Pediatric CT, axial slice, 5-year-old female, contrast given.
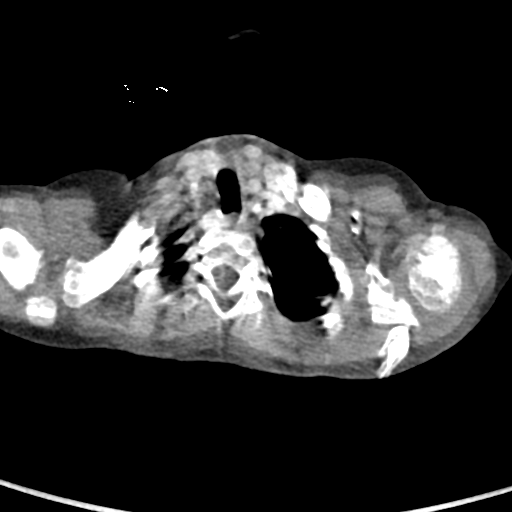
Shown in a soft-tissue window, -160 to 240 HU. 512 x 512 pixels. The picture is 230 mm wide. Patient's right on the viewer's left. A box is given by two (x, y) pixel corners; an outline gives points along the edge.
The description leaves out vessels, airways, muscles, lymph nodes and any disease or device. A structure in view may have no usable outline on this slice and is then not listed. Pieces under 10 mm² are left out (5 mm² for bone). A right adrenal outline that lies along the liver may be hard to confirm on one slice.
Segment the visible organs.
The right lung is at (166, 247)-(182, 261); (220, 171)-(239, 210); 1.2 cm². Left lung: outline (286, 218) (290, 218) (296, 228) (313, 235) (313, 243) (325, 257) (333, 279) (324, 293) (311, 297) (320, 312) (307, 317) (292, 315) (283, 309) (275, 291) (274, 274) (266, 258) (264, 238) (270, 232) (283, 229); 8.9 cm². The bones are at (0, 228)-(40, 289); (26, 297)-(54, 318); outline (133, 219) (144, 229) (153, 227) (153, 233) (139, 245) (138, 249) (141, 252) (151, 245) (155, 238) (156, 256) (143, 266) (138, 260) (109, 288) (77, 305) (78, 297) (64, 289) (65, 275) (70, 270) (79, 273) (82, 269) (76, 263) (89, 262) (106, 251); (134, 268)-(157, 298); outline (216, 210) (219, 210) (223, 216) (222, 221) (225, 224) (220, 228) (223, 231) (235, 232) (249, 238) (243, 242) (243, 245) (246, 248) (251, 248) (250, 254) (259, 260) (259, 265) (264, 270) (258, 269) (257, 276) (262, 282) (269, 285) (271, 294) (260, 289) (256, 291) (257, 298) (262, 305) (259, 312) (261, 317) (257, 326) (257, 315) (255, 313) (222, 318) (199, 292) (198, 284) (206, 286) (217, 306) (222, 312) (226, 313) (243, 294) (242, 291) (228, 293) (240, 278) (236, 266) (241, 269) (250, 261) (225, 242) (205, 253) (197, 252) (194, 257) (188, 258) (186, 254) (188, 251) (198, 245) (207, 231) (201, 221) (204, 216) (210, 214) (213, 219) (215, 218); outline (223, 251) (228, 252) (230, 254) (231, 262) (229, 264) (224, 263) (221, 265) (215, 265) (210, 270) (210, 273) (215, 284) (215, 289) (211, 286) (209, 281) (193, 266) (196, 263) (201, 262) (205, 256) (213, 258); outline (286, 166) (290, 167) (294, 173) (296, 191) (294, 193) (293, 201) (290, 202) (286, 200) (283, 204) (283, 209) (274, 209) (270, 213) (268, 213) (267, 212) (270, 209) (270, 199) (265, 195) (265, 192) (273, 191) (268, 186) (268, 183) (273, 179) (269, 176) (274, 177) (277, 175) (283, 175) (286, 172); (298, 184)-(330, 221); outline (313, 224) (325, 231) (327, 239) (325, 239) (324, 241) (329, 245) (329, 250) (331, 254) (338, 258) (345, 267) (347, 275) (352, 284) (352, 293) (349, 299) (345, 298) (345, 294) (341, 290) (340, 282) (336, 276) (336, 271) (330, 262) (330, 254) (324, 251) (318, 245) (318, 241) (320, 238) (310, 227); (323, 307)-(341, 329); outline (369, 264) (375, 266) (381, 275) (389, 281) (389, 283) (380, 287) (385, 292) (391, 293) (396, 302) (403, 299) (409, 305) (411, 313) (418, 324) (410, 324) (407, 327) (408, 348) (406, 353) (388, 374) (381, 377) (377, 374) (377, 370) (388, 354) (386, 348) (385, 353) (382, 355) (378, 352) (384, 345) (389, 331) (396, 326) (403, 326) (404, 324) (382, 323) (372, 319) (372, 305) (368, 301) (368, 284) (372, 279) (376, 283) (379, 280) (375, 275) (370, 275) (366, 272); (408, 236)-(459, 303). Skin surface at outline (234, 133) (261, 136) (306, 156) (361, 156) (396, 166) (434, 198) (478, 216) (510, 249) (511, 279) (507, 284) (510, 289) (485, 320) (452, 350) (414, 369) (373, 380) (294, 378) (221, 364) (176, 362) (105, 350) (55, 349) (1, 334) (1, 183) (46, 182) (91, 168) (135, 172) (198, 139).